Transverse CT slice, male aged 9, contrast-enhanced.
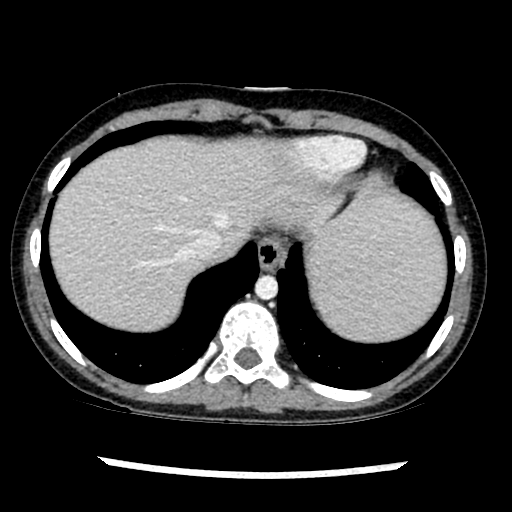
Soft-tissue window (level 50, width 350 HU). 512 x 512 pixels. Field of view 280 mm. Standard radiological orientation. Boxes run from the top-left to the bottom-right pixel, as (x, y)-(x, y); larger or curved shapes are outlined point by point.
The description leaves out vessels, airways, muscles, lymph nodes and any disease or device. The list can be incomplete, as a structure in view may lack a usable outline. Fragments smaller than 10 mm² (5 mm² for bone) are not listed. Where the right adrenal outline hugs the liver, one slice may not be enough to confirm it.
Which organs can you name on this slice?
Spinal canal, right lung, left lung, heart, esophagus, liver and spleen.
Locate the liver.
Outline (268, 133) (286, 136) (289, 154) (304, 170) (343, 192) (337, 210) (319, 228) (307, 235) (269, 227) (257, 229) (232, 255) (198, 271) (187, 281) (175, 317) (158, 329) (134, 331) (114, 327) (84, 313) (70, 301) (52, 265) (49, 228) (59, 195) (82, 169) (110, 150) (157, 136) (191, 135) (215, 139).
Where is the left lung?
Outline (295, 246) (299, 248) (307, 305) (332, 336) (362, 346) (401, 342) (421, 332) (445, 301) (445, 308) (439, 314) (439, 326) (425, 346) (400, 371) (380, 383) (368, 387) (336, 387) (317, 381) (290, 352) (278, 316) (278, 273) (286, 268); outline (410, 163) (414, 164) (425, 175) (435, 196) (435, 201) (437, 203) (436, 212) (433, 213) (419, 199) (417, 199) (402, 188) (402, 182) (406, 174) (406, 169); (443, 229)-(448, 246).
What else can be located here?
Spinal canal: (234, 347)-(262, 369)
Right lung: outline (45, 230) (51, 273) (65, 301) (88, 320) (124, 334) (153, 336) (173, 328) (184, 315) (188, 291) (194, 279) (231, 262) (249, 244) (255, 247) (257, 276) (251, 286) (227, 306) (207, 345) (188, 367) (160, 381) (129, 381) (96, 364) (60, 324) (40, 266); outline (148, 122) (185, 123) (187, 125) (191, 125) (191, 128) (161, 131) (159, 133) (153, 133) (144, 137) (140, 137) (130, 143) (123, 143) (121, 145) (110, 147) (98, 153) (86, 163) (81, 165) (65, 182) (63, 180) (69, 168) (99, 140) (113, 132) (119, 132) (121, 130)
Heart: outline (314, 134) (340, 134) (362, 140) (366, 147) (366, 155) (359, 170) (362, 172) (379, 167) (389, 174) (394, 186) (373, 189) (354, 197) (340, 187) (315, 176) (295, 159) (290, 151) (292, 137)
Esophagus: (258, 235)-(283, 271)
Spleen: outline (383, 189) (405, 194) (434, 221) (445, 251) (445, 287) (436, 309) (413, 331) (386, 341) (348, 339) (332, 330) (316, 308) (306, 274) (304, 248) (314, 233) (353, 200)
Bones: (29, 229)-(40, 266); outline (66, 158) (69, 158) (69, 165) (67, 169) (55, 186) (51, 190) (49, 190) (48, 180) (52, 171) (61, 161); outline (52, 320) (54, 320) (58, 324) (78, 350) (84, 364) (78, 362) (73, 358) (60, 343) (51, 327); outline (212, 343) (216, 347) (215, 350) (204, 360) (199, 371) (191, 380) (176, 388) (164, 392) (150, 392) (146, 390) (146, 387) (169, 380) (196, 364) (206, 355); outline (245, 303) (261, 306) (273, 320) (277, 335) (273, 357) (277, 367) (287, 375) (288, 379) (283, 387) (278, 387) (263, 377) (248, 383) (240, 381) (231, 374) (223, 376) (216, 382) (210, 382) (205, 377) (224, 349) (220, 332) (226, 315) (235, 306) with a hole (248, 344) (257, 350) (262, 362) (245, 370) (233, 360) (233, 357) (241, 347); outline (311, 384) (320, 384) (341, 390) (364, 391) (369, 393) (370, 395) (362, 400) (353, 402) (335, 400) (318, 393) (311, 386); outline (449, 316) (453, 318) (450, 330) (439, 347) (429, 356) (427, 354) (428, 348) (441, 325); outline (431, 172) (439, 176) (447, 186) (451, 197) (451, 201) (448, 204) (446, 204) (441, 199) (435, 190) (430, 178); (454, 236)-(466, 272)
Skin surface: outline (174, 82) (317, 88) (359, 94) (403, 112) (443, 149) (465, 183) (477, 210) (485, 241) (487, 275) (475, 329) (455, 364) (429, 392) (393, 413) (347, 423) (252, 425) (185, 421) (142, 415) (95, 399) (69, 384) (46, 361) (24, 326) (12, 286) (12, 232) (25, 190) (49, 150) (87, 113) (124, 92)